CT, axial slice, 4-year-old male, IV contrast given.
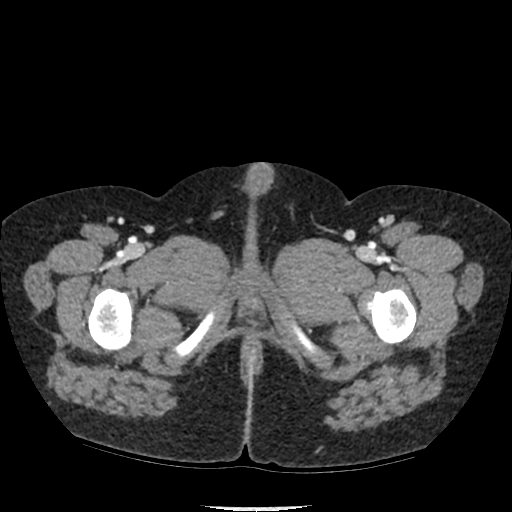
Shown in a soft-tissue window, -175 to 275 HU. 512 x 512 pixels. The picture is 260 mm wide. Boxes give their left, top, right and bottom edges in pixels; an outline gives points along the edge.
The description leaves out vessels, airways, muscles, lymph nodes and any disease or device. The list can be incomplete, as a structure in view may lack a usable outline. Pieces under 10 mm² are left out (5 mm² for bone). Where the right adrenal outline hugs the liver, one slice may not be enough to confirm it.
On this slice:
[{"structure": "right proximal femur", "location": ["outline (107, 289) (124, 293) (130, 304) (129, 340) (123, 347) (117, 349) (108, 349) (97, 343) (92, 337) (88, 325) (89, 316) (97, 296)"]},
{"structure": "left proximal femur", "location": ["outline (391, 290) (400, 290) (404, 293) (409, 300) (416, 317) (413, 328) (409, 334) (396, 342) (385, 341) (379, 336) (374, 326) (371, 312) (368, 309) (368, 304) (372, 300) (375, 292) (384, 293)"]},
{"structure": "other bones", "location": ["outline (210, 313) (213, 315) (212, 322) (201, 339) (188, 353) (180, 355) (177, 352) (176, 347) (187, 339)", "outline (295, 327) (311, 344) (313, 347) (312, 350) (308, 349) (298, 338) (298, 335) (294, 329)"]},
{"structure": "skin surface", "location": ["outline (252, 162) (298, 166) (319, 174) (352, 194) (386, 185) (448, 190) (485, 204) (510, 222) (510, 300) (489, 358) (457, 412) (419, 449) (370, 463) (308, 469) (245, 459) (219, 463) (156, 459) (105, 447) (78, 436) (58, 417) (38, 389) (22, 358) (1, 300) (1, 221) (34, 200) (67, 190) (112, 185) (157, 193) (202, 170)"]}]